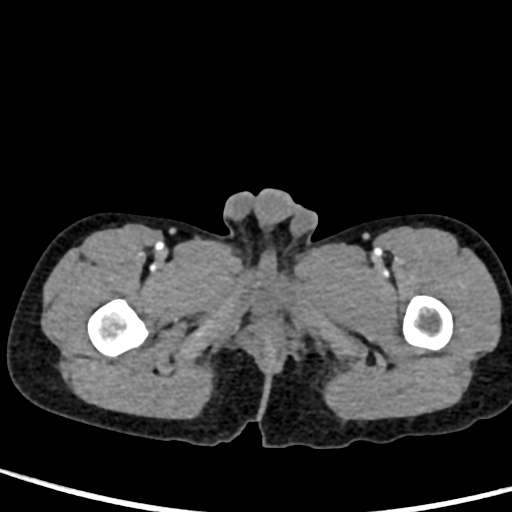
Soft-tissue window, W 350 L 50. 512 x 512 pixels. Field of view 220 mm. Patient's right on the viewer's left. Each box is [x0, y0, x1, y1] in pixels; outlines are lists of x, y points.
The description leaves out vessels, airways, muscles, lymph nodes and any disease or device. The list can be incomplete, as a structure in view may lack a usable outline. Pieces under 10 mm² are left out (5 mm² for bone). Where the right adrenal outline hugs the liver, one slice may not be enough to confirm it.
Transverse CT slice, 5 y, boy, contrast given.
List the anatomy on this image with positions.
[{"structure": "gonads (testes)", "location": ["[228, 194, 252, 219]", "[290, 212, 315, 236]"], "area": "1.8 cm²"},
{"structure": "right proximal femur", "location": ["[87, 299, 146, 355]"], "area": "4.3 cm²"},
{"structure": "left proximal femur", "location": ["[403, 296, 452, 349]"], "area": "4.0 cm²"},
{"structure": "skin surface", "location": ["outline 257,190 283,192 307,209 315,210 319,215 317,222 327,231 390,216 437,214 458,220 481,235 510,270 510,409 452,433 335,449 276,448 252,434 244,434 219,445 192,445 145,439 79,423 34,405 18,391 4,361 4,343 16,305 35,264 60,232 87,216 110,212 170,218 212,227 220,221 233,197"]}]